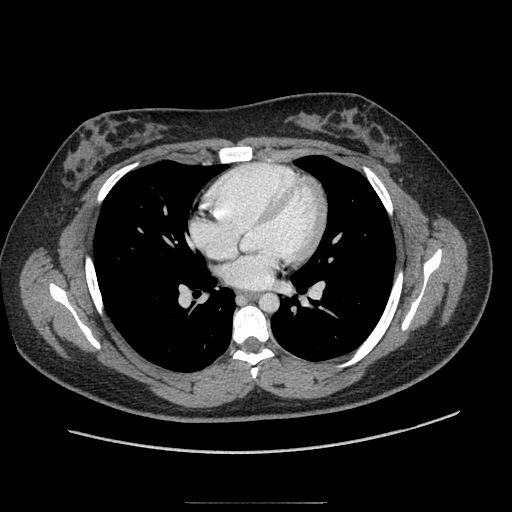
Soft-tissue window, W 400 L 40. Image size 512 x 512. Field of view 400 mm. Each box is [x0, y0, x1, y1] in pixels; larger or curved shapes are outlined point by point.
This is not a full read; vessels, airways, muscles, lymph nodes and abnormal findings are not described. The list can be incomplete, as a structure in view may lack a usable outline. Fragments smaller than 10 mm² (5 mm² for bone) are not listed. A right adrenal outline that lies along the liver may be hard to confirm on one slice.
Transverse CT slice, female, 16 years old, with intravenous and oral contrast.
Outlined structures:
- Spinal canal: [243, 337, 260, 351]
- Right lung: outline 164,160 187,166 223,166 195,194 187,212 183,238 195,256 202,256 205,269 216,282 213,289 218,292 228,288 233,293 235,306 231,315 231,335 222,353 194,371 176,371 154,363 125,339 104,306 94,263 94,235 102,203 108,193 127,174 with a hole 164,202 168,207 166,216 161,210 with a hole 137,225 145,232 143,235 135,228 with a hole 170,232 178,241 175,250 161,238 162,233 168,236 with a hole 179,283 185,283 195,295 200,293 197,287 212,292 189,318 177,302
- Left lung: outline 306,156 324,156 354,170 369,183 385,210 395,248 391,287 373,328 350,351 316,360 289,351 278,342 272,331 272,317 286,298 295,297 298,302 298,306 289,307 293,316 302,308 315,308 337,317 321,303 314,303 322,300 326,287 324,279 300,293 290,278 313,256 328,223 328,194 324,185 315,175 295,163 with a hole 342,230 342,237 332,245 331,239 with a hole 330,255 334,260 329,264 327,258
- Heart: outline 245,162 293,166 313,176 325,192 327,215 323,233 306,261 287,275 266,280 224,275 211,266 191,237 189,216 201,189 220,172
- Esophagus: [243, 291, 261, 300]
- Right breast: outline 142,108 197,112 204,120 205,130 197,138 155,145 118,161 96,176 58,215 43,215 36,205 36,188 49,162 67,138 96,115
- Left breast: outline 314,92 360,95 394,115 421,143 419,166 410,173 403,173 355,149 316,138 271,132 259,125 258,111 266,102
- Bones: outline 50,284 54,284 65,292 67,301 76,313 79,320 90,330 91,335 99,344 98,348 93,345 86,337 71,311 61,302 53,298 50,293; outline 88,259 93,266 97,287 101,297 101,304 99,310 97,309 94,303 86,280 85,267 86,261; outline 136,163 137,164 135,166 125,172 113,184 102,199 98,199 98,195 102,186 115,172; [220, 147, 251, 162]; outline 265,349 270,350 273,353 273,355 261,359 254,364 251,364 244,360 236,359 233,356 239,350 246,354 258,354; [234, 306, 268, 343]; [251, 368, 258, 377]; outline 400,274 402,277 402,283 398,302 385,331 375,345 363,357 353,363 344,365 356,355 378,324 384,313 396,280; outline 365,168 367,168 375,175 388,193 392,207 391,212 386,208 370,182 364,169; outline 438,250 441,250 440,262 438,266 430,273 426,281 426,291 423,294 425,300 422,300 418,304 409,324 405,329 403,329 402,324 405,317 408,314 413,302 419,296 419,293 424,283 424,264
- Skin surface: outline 311,92 357,94 394,115 445,165 481,218 491,250 489,295 473,332 443,366 405,389 342,411 240,423 181,423 133,415 85,397 50,379 23,357 14,338 1,291 1,244 50,160 81,124 116,110 230,108